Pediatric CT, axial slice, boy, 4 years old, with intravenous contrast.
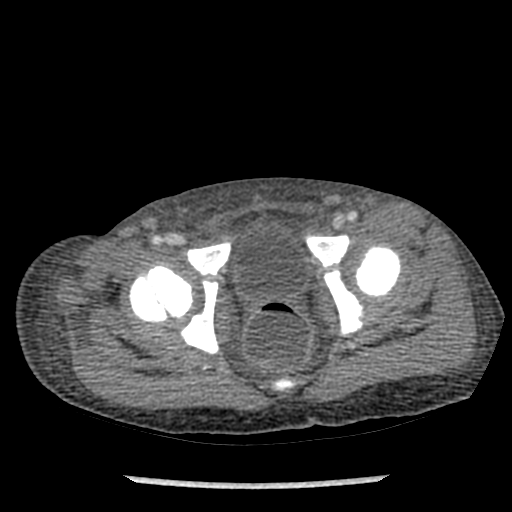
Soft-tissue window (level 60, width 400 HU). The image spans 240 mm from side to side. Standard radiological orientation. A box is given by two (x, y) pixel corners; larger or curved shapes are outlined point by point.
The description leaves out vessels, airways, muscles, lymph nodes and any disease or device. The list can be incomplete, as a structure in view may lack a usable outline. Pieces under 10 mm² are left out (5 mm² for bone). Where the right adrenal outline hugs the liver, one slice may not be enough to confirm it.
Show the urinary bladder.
Outline (261, 225) (285, 228) (297, 240) (308, 266) (307, 284) (300, 292) (265, 299) (245, 297) (238, 292) (234, 277) (234, 250) (250, 231).
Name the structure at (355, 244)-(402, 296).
Left femoral head.
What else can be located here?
Rectum: outline (275, 301) (284, 301) (303, 308) (312, 322) (314, 340) (310, 355) (301, 367) (270, 372) (255, 367) (246, 359) (243, 351) (243, 334) (253, 313) (262, 304)
Right femoral head: outline (155, 265) (165, 265) (175, 269) (188, 280) (191, 286) (191, 306) (185, 314) (177, 319) (160, 322) (145, 321) (139, 318) (130, 306) (129, 294) (132, 284) (141, 272)
Other bones: outline (205, 280) (217, 283) (217, 292) (215, 296) (216, 300) (213, 307) (213, 332) (218, 348) (214, 353) (210, 353) (188, 344) (181, 334) (182, 330) (191, 321) (192, 317) (200, 314) (204, 310) (205, 291) (202, 283); (187, 243)-(230, 275); (273, 380)-(292, 389); (306, 235)-(349, 267); outline (334, 270) (337, 270) (339, 272) (339, 278) (345, 288) (355, 296) (358, 303) (362, 307) (362, 313) (358, 318) (362, 323) (361, 326) (354, 331) (344, 334) (341, 331) (341, 322) (336, 303) (324, 279) (326, 273)
Skin surface: outline (258, 177) (322, 179) (394, 194) (431, 212) (462, 240) (486, 275) (501, 308) (495, 344) (479, 379) (466, 397) (419, 415) (341, 427) (245, 437) (166, 435) (119, 425) (75, 407) (54, 395) (36, 378) (18, 339) (15, 303) (24, 273) (43, 250) (64, 238) (104, 231) (160, 198) (208, 184)